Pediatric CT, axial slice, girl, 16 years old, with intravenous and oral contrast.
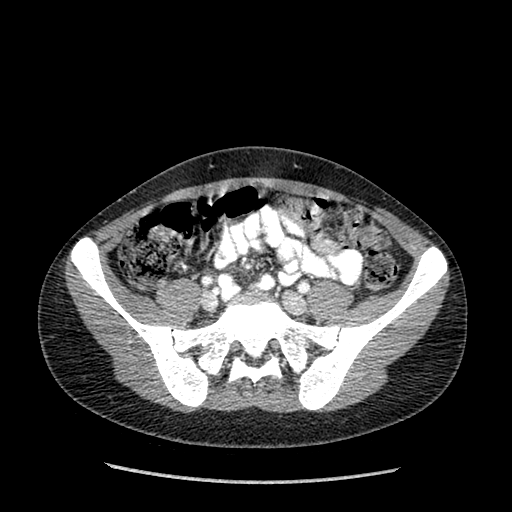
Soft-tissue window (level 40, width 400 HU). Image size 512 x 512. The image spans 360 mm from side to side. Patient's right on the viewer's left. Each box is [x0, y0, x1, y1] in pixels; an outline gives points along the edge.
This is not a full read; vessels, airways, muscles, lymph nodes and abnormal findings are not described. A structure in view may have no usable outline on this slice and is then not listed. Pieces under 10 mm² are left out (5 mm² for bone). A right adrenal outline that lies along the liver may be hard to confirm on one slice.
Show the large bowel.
Outline 179,199 191,200 195,208 197,228 191,251 172,266 160,285 146,290 131,286 118,266 117,251 120,242 142,215 157,206; outline 277,192 336,200 380,223 389,236 391,249 399,262 399,273 393,284 381,291 365,288 363,253 303,227 273,203 271,196.
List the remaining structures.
- Small bowel: outline 243,185 259,187 289,221 309,234 326,238 343,250 359,252 362,267 358,280 350,286 329,277 304,275 287,287 245,290 223,302 213,262 197,255 199,209 196,199 199,195 215,196
- Bone: outline 83,238 88,238 97,247 103,275 112,295 135,320 179,330 208,326 217,321 228,306 242,303 255,306 275,304 291,319 309,326 358,326 373,321 396,304 412,280 420,257 429,248 440,251 447,268 433,286 361,349 337,392 322,407 308,409 298,397 302,374 317,358 330,352 308,337 304,339 305,366 298,372 286,359 275,338 270,338 256,356 234,340 219,369 215,373 205,373 205,399 197,406 189,406 169,392 148,343 83,278 72,260 72,250 with a hole 197,343 206,351 196,365 179,353; outline 273,357 277,359 279,370 281,373 280,376 271,374 264,375 256,381 253,381 248,376 245,375 233,380 229,379 232,365 236,359 239,359 248,367 259,369
- Body surface (skin): outline 242,146 286,148 341,164 401,202 446,243 463,278 467,333 463,356 453,379 426,408 390,427 326,445 268,450 204,447 165,441 112,423 83,408 57,383 40,346 37,310 42,283 63,245 101,210 163,170 200,154